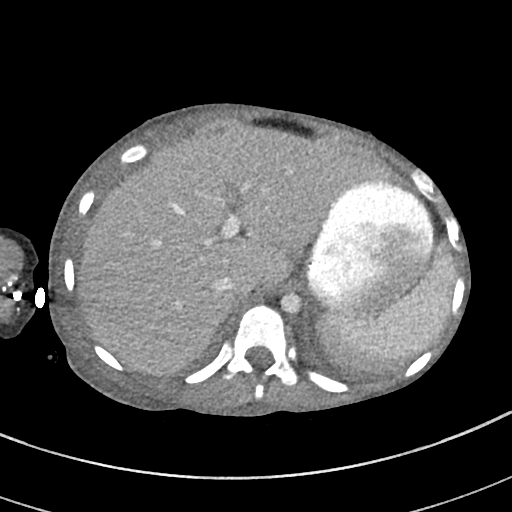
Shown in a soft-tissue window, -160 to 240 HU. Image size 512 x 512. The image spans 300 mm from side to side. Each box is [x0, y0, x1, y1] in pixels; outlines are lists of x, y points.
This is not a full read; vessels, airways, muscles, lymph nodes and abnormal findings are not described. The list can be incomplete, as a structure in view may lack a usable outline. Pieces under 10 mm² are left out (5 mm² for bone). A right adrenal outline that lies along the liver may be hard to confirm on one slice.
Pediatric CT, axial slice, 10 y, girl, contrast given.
Anatomy:
Liver: outline 223,118 318,142 377,162 396,171 410,187 379,177 355,183 329,207 306,249 281,283 258,291 254,290 256,283 252,279 238,281 233,286 235,305 215,337 192,363 170,375 152,375 128,369 96,340 78,306 79,273 90,226 107,195 137,166 182,136; about 154.0 cm² on this slice
Spinal canal: outline 255,346 264,347 268,349 272,354 273,361 268,367 264,369 257,369 246,358 247,351
Stomach: outline 370,180 391,182 420,199 431,221 433,249 424,273 410,290 381,311 357,317 325,307 314,297 307,282 306,265 311,246 330,208 347,191; about 45.0 cm² on this slice
Spleen: outline 443,235 451,247 456,271 449,321 442,334 397,375 358,382 336,373 316,346 316,315 323,310 332,310 354,319 369,319 381,314 423,279; about 33.0 cm² on this slice
Skeleton: [64, 260, 73, 289]; [79, 193, 93, 213]; [95, 346, 121, 369]; [122, 146, 145, 161]; outline 225,344 231,349 231,356 220,367 211,375 199,382 190,383 186,380 189,376 210,364 218,356; outline 260,306 272,310 281,320 283,338 285,340 284,355 288,366 296,377 294,383 284,382 275,373 266,374 265,372 276,361 272,351 264,344 254,344 245,351 244,359 251,367 251,371 247,372 242,369 229,379 224,377 230,372 228,365 235,355 235,341 244,315 249,310; [256, 385, 262, 397]; [289, 349, 295, 358]; outline 311,373 319,374 343,384 346,387 346,389 339,392 324,389 311,379; [406, 353, 430, 375]; outline 416,170 419,170 424,173 431,181 434,189 437,192 437,197 434,200 431,201 425,198 421,193 412,177 412,174; [446, 220, 462, 251]; [452, 280, 463, 311]
Outer skin contour: outline 212,102 280,108 361,128 407,156 434,180 463,233 470,269 469,296 451,341 413,383 367,401 308,413 273,413 244,418 180,409 145,411 110,399 79,377 66,360 52,322 44,312 36,313 16,334 1,338 1,227 20,233 43,252 72,187 109,146 154,116